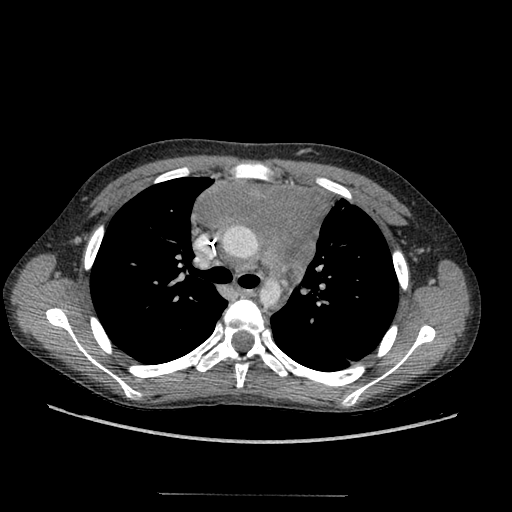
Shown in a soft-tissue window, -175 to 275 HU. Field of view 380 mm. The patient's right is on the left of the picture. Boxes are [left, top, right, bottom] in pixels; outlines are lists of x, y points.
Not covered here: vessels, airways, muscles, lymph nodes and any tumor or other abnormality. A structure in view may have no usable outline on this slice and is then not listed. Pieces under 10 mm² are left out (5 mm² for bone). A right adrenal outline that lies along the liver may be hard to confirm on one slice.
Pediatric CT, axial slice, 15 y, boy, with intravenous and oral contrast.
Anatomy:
Vertebral canal: [232, 331, 253, 353]
Right lung: outline 177,178 207,178 210,181 191,205 189,242 192,253 189,263 196,270 224,268 231,278 225,283 211,282 226,305 208,337 174,359 145,363 121,349 106,332 92,300 90,277 116,213 147,188 with a hole 163,237 174,239 178,243 167,242 162,239 with a hole 180,248 184,251 182,260 190,274 182,282 167,288 165,285 181,270 176,266 174,257
Left lung: outline 341,200 364,212 379,229 397,279 397,306 381,338 368,353 358,359 345,356 345,367 323,371 303,365 284,352 274,338 270,319 288,302 294,291 302,296 311,292 312,288 303,280 316,255 322,224 with a hole 318,263 325,265 316,273 313,268 with a hole 321,281 326,288 318,293 317,284 with a hole 317,295 330,304 318,307 315,304
Esophagus: [237, 287, 256, 296]
Bone: outline 52,308 58,308 64,313 77,342 94,360 118,377 130,388 138,392 140,395 131,392 130,397 126,395 123,388 115,378 94,364 80,350 66,329 51,324 46,317 45,313; outline 100,227 103,230 103,234 93,261 87,269 84,265 85,253 92,236; outline 92,318 97,320 109,341 111,348 111,351 109,353 104,351 100,347 94,337 90,321; outline 241,299 249,300 257,307 263,320 263,328 269,332 273,343 296,363 319,372 338,372 362,366 362,373 352,382 339,386 327,385 297,375 285,366 283,368 287,373 281,376 260,359 259,353 247,355 255,339 246,329 236,331 231,337 231,344 238,359 228,356 204,371 197,369 194,364 170,373 143,378 130,371 132,366 164,364 188,354 213,334 216,327 223,323 230,306 with a hole 260,331 273,356 264,351 258,335 with a hole 222,333 225,334 224,340 202,356 201,354 212,346; outline 181,168 186,168 187,173 162,181 157,182 155,180 167,172; [235, 364, 247, 387]; [236, 164, 268, 179]; outline 320,178 325,178 331,182 342,186 350,193 351,196 348,198 329,190 317,181; outline 424,325 428,325 435,331 434,337 430,342 424,342 418,345 401,364 392,372 369,385 352,404 347,405 343,403 344,400 351,393 381,377 394,367 406,355 414,344 420,329; outline 393,326 395,326 397,329 395,339 387,352 380,356 378,355 378,352 381,342 386,333; [393, 252, 408, 288]
Body surface (skin): outline 187,138 258,144 323,144 372,158 401,176 451,226 475,276 480,298 479,325 464,359 438,379 380,409 348,413 310,413 242,405 135,409 99,397 39,361 18,342 12,331 2,296 9,274 81,186 102,166 147,144